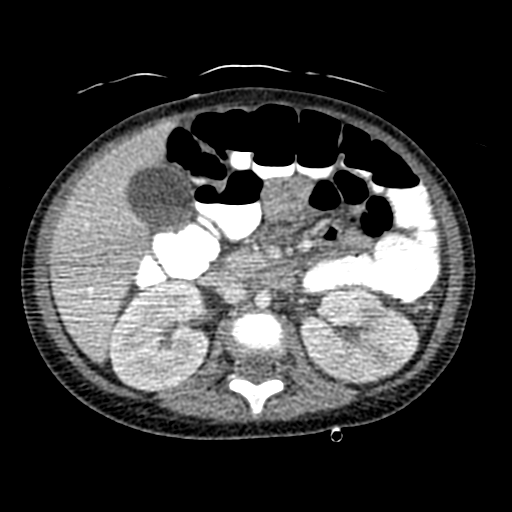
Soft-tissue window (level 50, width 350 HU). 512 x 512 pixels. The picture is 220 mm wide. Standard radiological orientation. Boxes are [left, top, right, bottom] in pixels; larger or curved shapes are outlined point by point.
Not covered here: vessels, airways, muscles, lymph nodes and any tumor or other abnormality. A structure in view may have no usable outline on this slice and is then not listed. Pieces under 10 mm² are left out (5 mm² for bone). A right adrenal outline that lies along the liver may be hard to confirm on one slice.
Transverse CT slice, 2 y, boy, IV and oral contrast given.
Outlined structures:
- Liver: outline 166,119 177,122 165,136 161,161 136,169 125,185 125,200 148,229 149,239 109,332 107,360 99,365 75,342 56,305 49,277 54,230 70,193 101,158 121,143
- Right kidney: outline 171,280 188,281 201,295 205,313 192,317 188,324 192,329 206,333 206,354 198,368 173,387 159,391 135,389 124,383 114,371 109,356 110,336 128,304 140,291
- Gallbladder: outline 149,166 161,166 172,170 187,184 191,196 191,212 187,222 182,226 170,230 155,229 145,224 130,206 126,196 129,180 135,172
- Large intestine: outline 256,103 290,104 324,112 379,139 410,164 431,200 439,241 439,275 423,296 406,303 361,285 318,292 309,292 302,286 303,275 322,260 365,254 394,225 395,215 389,198 375,191 361,172 339,163 323,179 309,178 300,173 265,179 260,188 261,223 255,230 232,243 221,240 217,256 192,279 169,278 136,288 134,272 152,236 185,227 193,213 190,185 179,172 161,164 168,134 174,128 188,124 202,110
- Duodenum: outline 207,272 232,273 241,276 251,276 259,272 270,272 292,276 295,278 295,282 293,288 288,291 280,291 258,282 250,283 244,286 197,285 195,282 199,276
- Pancreas: outline 240,248 250,248 259,252 265,258 266,264 260,270 251,274 239,274 231,271 226,264 226,258
- Spinal canal: outline 253,351 263,352 272,361 272,371 270,376 264,380 257,382 249,380 244,375 241,366 242,356 248,352
- Small intestine: outline 337,165 361,175 374,194 387,198 393,223 372,247 314,249 300,236 301,229 307,225 305,221 272,224 264,218 264,182 291,176 324,181
- Left kidney: outline 346,288 367,292 403,314 417,330 419,340 415,351 389,377 368,383 342,381 317,367 305,351 300,333 301,321 318,313 325,295
- Skeleton: outline 234,379 245,380 254,385 259,385 269,380 276,379 283,384 283,387 279,391 269,395 264,400 261,409 255,413 248,399 240,392 237,392 230,388 229,384; outline 247,314 268,314 272,316 279,324 281,330 281,336 278,339 279,343 277,345 265,348 262,346 251,347 240,342 232,332 235,327 235,322
- Outer skin contour: outline 237,87 318,95 352,104 380,117 408,137 433,162 453,188 463,208 473,243 475,283 461,340 435,381 416,399 391,415 337,431 287,437 197,440 157,435 123,425 85,405 54,376 35,345 22,302 22,251 32,216 54,178 97,136 137,112 179,98